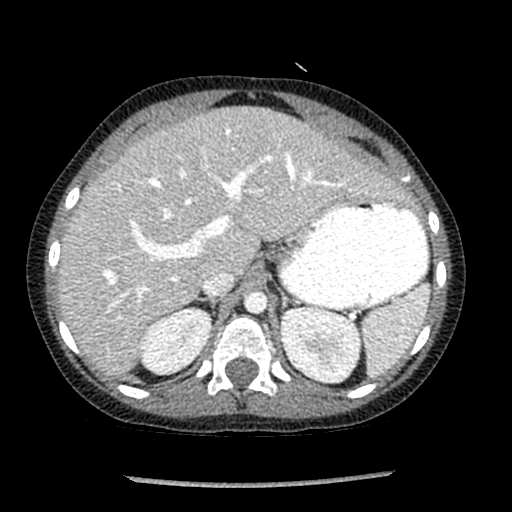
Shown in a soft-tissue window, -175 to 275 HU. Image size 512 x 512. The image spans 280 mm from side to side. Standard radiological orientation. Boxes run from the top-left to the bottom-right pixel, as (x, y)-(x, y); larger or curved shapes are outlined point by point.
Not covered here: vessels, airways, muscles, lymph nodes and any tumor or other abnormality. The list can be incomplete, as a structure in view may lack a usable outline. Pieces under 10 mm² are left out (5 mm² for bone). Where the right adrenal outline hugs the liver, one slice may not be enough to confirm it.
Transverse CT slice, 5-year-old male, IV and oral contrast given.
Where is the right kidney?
Outline (193, 307) (203, 309) (211, 320) (211, 329) (203, 349) (188, 365) (175, 373) (158, 375) (148, 370) (142, 364) (139, 356) (139, 343) (145, 330) (169, 314).
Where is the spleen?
Outline (424, 283) (430, 286) (430, 296) (416, 337) (390, 369) (369, 377) (366, 372) (362, 338) (364, 317) (368, 312) (401, 298).
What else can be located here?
- Liver: outline (238, 105) (274, 110) (303, 122) (381, 176) (404, 199) (358, 196) (324, 205) (290, 233) (262, 241) (241, 275) (227, 269) (216, 271) (203, 281) (192, 301) (150, 322) (139, 336) (136, 363) (129, 370) (118, 375) (100, 370) (77, 344) (62, 311) (61, 255) (72, 215) (97, 177) (140, 141) (197, 115)
- Right adrenal gland: (197, 295)-(214, 308)
- Spinal canal: (226, 358)-(258, 385)
- Left adrenal gland: (276, 284)-(297, 310)
- Stomach: outline (349, 200) (386, 201) (410, 210) (418, 218) (427, 238) (427, 272) (407, 292) (374, 307) (337, 310) (300, 301) (282, 285) (278, 266) (314, 217) (335, 204)
- Left kidney: outline (296, 307) (313, 307) (339, 314) (357, 328) (361, 342) (360, 352) (347, 378) (335, 383) (317, 381) (306, 376) (290, 362) (282, 342) (281, 320) (287, 310)
- Skeleton: (48, 241)-(60, 266); (59, 322)-(78, 352); (65, 188)-(79, 208); (119, 385)-(148, 398); outline (237, 318) (247, 318) (257, 323) (268, 347) (269, 363) (271, 365) (278, 361) (289, 377) (286, 381) (275, 375) (272, 368) (269, 367) (267, 371) (269, 377) (277, 386) (273, 395) (254, 390) (249, 386) (258, 375) (259, 366) (247, 356) (234, 357) (225, 364) (224, 372) (232, 385) (227, 389) (221, 388) (214, 394) (208, 393) (208, 384) (214, 375) (213, 369) (202, 376) (197, 375) (204, 360) (208, 360) (213, 366) (212, 356) (224, 330); (348, 384)-(374, 398); (403, 176)-(409, 181); (411, 327)-(429, 353); (428, 212)-(438, 233); (436, 262)-(446, 286)
- Outer skin contour: outline (203, 75) (296, 78) (333, 88) (356, 99) (404, 139) (447, 202) (457, 224) (465, 263) (460, 314) (433, 370) (410, 396) (388, 412) (340, 430) (292, 434) (175, 433) (126, 423) (106, 415) (68, 383) (54, 362) (36, 324) (26, 281) (30, 235) (46, 194) (84, 141) (118, 105) (149, 86)